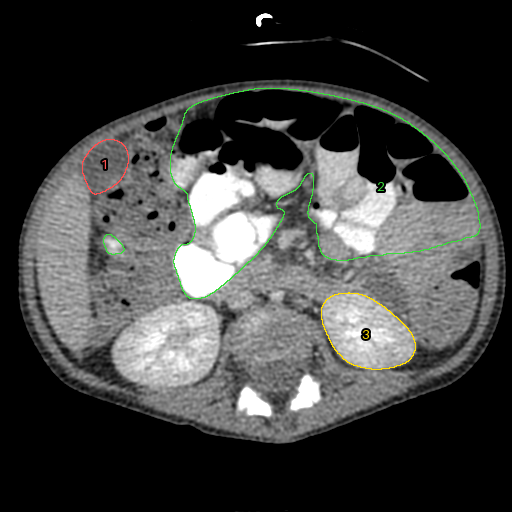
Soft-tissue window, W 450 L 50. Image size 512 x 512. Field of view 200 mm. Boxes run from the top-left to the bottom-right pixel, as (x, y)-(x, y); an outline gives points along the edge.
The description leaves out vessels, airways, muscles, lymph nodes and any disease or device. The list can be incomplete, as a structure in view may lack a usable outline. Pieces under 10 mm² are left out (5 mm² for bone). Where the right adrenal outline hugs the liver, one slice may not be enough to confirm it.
CT, axial slice, female aged 3, IV and oral contrast given.
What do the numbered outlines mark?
1: gallbladder
2: small intestine
3: left kidney
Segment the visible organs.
[{"structure": "liver", "location": ["outline (75, 173) (84, 186) (88, 205) (86, 275) (89, 324) (85, 344) (73, 352) (61, 341) (48, 317) (37, 274) (36, 241) (52, 197)"], "area": "about 11.1 cm² on this slice"},
{"structure": "gallbladder", "location": ["(82, 139)-(128, 194)"], "area": "about 3.0 cm² on this slice"},
{"structure": "large intestine", "location": ["outline (167, 115) (176, 116) (179, 122) (168, 156) (168, 169) (174, 185) (183, 195) (192, 230) (191, 236) (177, 245) (169, 256) (176, 293) (143, 311) (104, 341) (93, 344) (92, 283) (111, 259) (126, 252) (125, 244) (113, 231) (94, 222) (94, 201) (117, 187) (126, 176) (131, 161) (127, 136)", "outline (475, 237) (481, 251) (481, 277) (471, 322) (451, 345) (429, 347) (376, 293) (367, 273) (373, 262) (385, 256) (444, 249)"], "area": "about 33.2 cm² on this slice"},
{"structure": "small intestine", "location": ["(103, 234)-(124, 254)", "outline (254, 88) (289, 88) (334, 95) (381, 108) (407, 121) (432, 140) (465, 179) (478, 211) (478, 233) (420, 251) (348, 260) (330, 259) (321, 253) (316, 224) (308, 217) (313, 188) (313, 176) (308, 173) (295, 190) (277, 201) (277, 207) (284, 211) (283, 217) (258, 253) (214, 292) (201, 298) (189, 298) (182, 290) (173, 259) (177, 248) (192, 239) (195, 225) (187, 194) (174, 183) (170, 173) (172, 146) (189, 107) (213, 97)"], "area": "about 64.7 cm² on this slice"},
{"structure": "right kidney", "location": ["outline (188, 301) (210, 306) (219, 322) (219, 349) (210, 371) (193, 383) (171, 387) (144, 385) (121, 375) (111, 358) (111, 348) (117, 336) (151, 311)"], "area": "about 11.3 cm² on this slice"},
{"structure": "duodenum", "location": ["outline (263, 269) (280, 270) (299, 276) (319, 280) (326, 283) (328, 289) (324, 295) (314, 296) (280, 285) (261, 285) (254, 283) (250, 278) (250, 275) (253, 272)"], "area": "about 1.9 cm² on this slice"},
{"structure": "left kidney", "location": ["outline (348, 292) (373, 299) (408, 328) (415, 342) (415, 350) (408, 361) (394, 367) (371, 369) (353, 365) (337, 353) (322, 324) (321, 307) (330, 296)"], "area": "about 8.1 cm² on this slice"},
{"structure": "skeleton", "location": ["(238, 388)-(270, 416)", "(291, 376)-(319, 410)"]},
{"structure": "outer skin contour", "location": ["outline (266, 80) (305, 80) (383, 98) (433, 127) (467, 163) (491, 199) (508, 258) (507, 293) (487, 346) (458, 379) (440, 389) (324, 433) (285, 443) (212, 435) (97, 399) (67, 385) (54, 374) (34, 345) (18, 297) (20, 232) (40, 184) (79, 140) (117, 118) (188, 92) (223, 84)"]}]